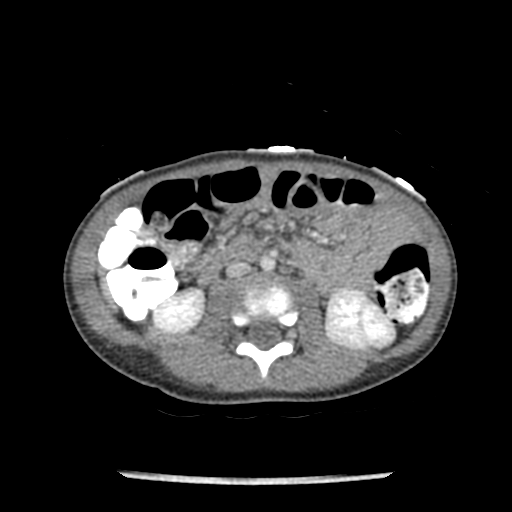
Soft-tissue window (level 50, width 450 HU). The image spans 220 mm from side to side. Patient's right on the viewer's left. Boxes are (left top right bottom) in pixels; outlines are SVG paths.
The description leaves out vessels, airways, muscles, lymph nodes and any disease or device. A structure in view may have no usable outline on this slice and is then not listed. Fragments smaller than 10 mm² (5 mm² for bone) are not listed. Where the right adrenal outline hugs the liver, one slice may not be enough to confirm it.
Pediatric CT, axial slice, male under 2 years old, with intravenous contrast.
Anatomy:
| Structure | Location |
|---|---|
| Liver | (98 267 114 306) |
| Large intestine | outline M131 206L142 215L141 227L152 230L158 245L168 254L178 282L176 291L149 308L145 318L139 321L128 319L114 301L106 276L107 270L98 258V248L106 231L121 211Z; outline M399 238L415 239L425 243L432 269L431 290L426 310L421 319L407 329L394 325L379 307L374 299L371 283L376 266Z |
| Small intestine | outline M245 164L295 167L325 176L363 178L376 188L382 203L414 216L427 238L399 236L393 240L371 271V295L353 287H338L326 297L308 281L296 260L279 244L268 246L253 261L242 257L229 260L216 279L201 285L196 280L200 272L243 232L262 241L278 236L288 244L301 236L327 250H344L345 240L341 232H322L311 222L328 207L327 204L320 203L307 211H279L265 204L245 212L224 230L216 223L196 256L176 271L156 232L142 226L144 216L136 205L139 196L163 178Z |
| Right kidney | (153 287 205 334) |
| Left kidney | outline M341 288L358 290L381 310L395 329V337L391 344L377 350L352 348L335 344L327 337L325 331L326 309L330 296Z |
| Bones | (233 315 247 325); outline M242 342H248L262 351H267L281 342H289L292 345V351L288 354L278 356L269 365L267 373L263 377L259 366L253 358L245 354H239L236 351L237 347Z; outline M273 287L280 288L287 294L289 303L288 307L283 312L285 314L290 312H296V319L291 325H286L282 323L278 319L277 315L270 314L267 310H264L256 314L249 313L251 310L246 304L249 298V292H252L250 296L252 299L258 300L265 293L269 292L270 288Z |
| Skin surface | outline M268 147L310 150L385 172L405 181L423 197L445 230L456 267L453 307L435 346L414 366L382 384L347 397L309 403L224 406L191 403L135 381L108 365L78 332L64 292L66 254L83 218L106 190L134 174L165 168L203 154Z |